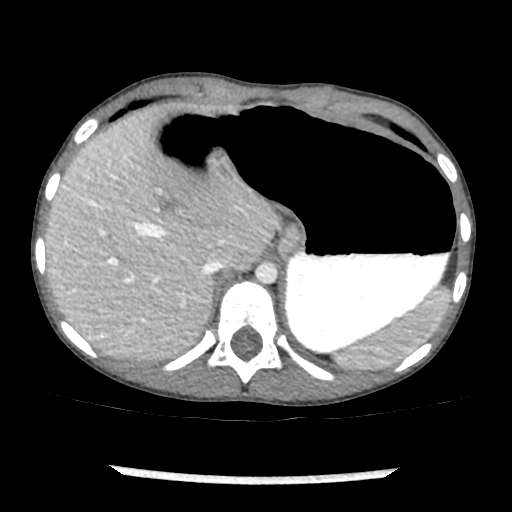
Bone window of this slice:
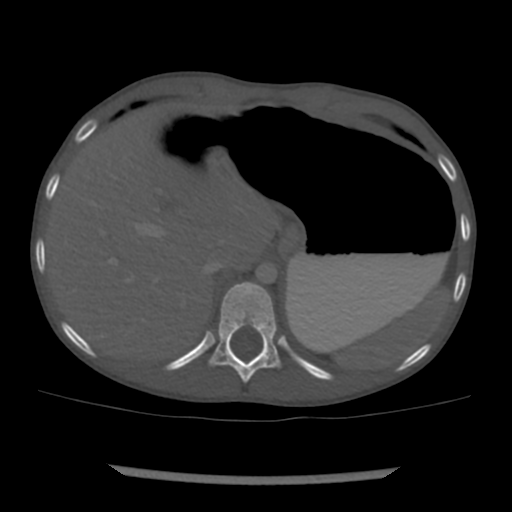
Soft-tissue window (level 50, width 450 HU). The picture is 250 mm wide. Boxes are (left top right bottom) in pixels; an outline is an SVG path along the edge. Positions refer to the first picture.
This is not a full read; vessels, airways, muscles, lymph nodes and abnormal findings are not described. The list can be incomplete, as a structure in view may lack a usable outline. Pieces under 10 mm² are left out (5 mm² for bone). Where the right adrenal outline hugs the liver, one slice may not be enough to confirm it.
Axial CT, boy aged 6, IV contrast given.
Anatomy:
| Structure | Location |
|---|---|
| Spinal canal | outline M243 327H250L256 330L262 342L261 349L258 353L250 358H243L238 356L230 346L232 335L238 329Z |
| Liver | outline M166 103L234 106L215 111L178 109L170 112L153 130L154 148L161 158L201 178L211 174L213 158L221 154L236 178L272 208L277 216V227L272 239L250 267L221 268L211 275L209 313L199 335L189 347L163 359H122L94 348L62 313L48 278L45 234L60 183L80 151L125 118Z |
| Spleen | outline M440 286L446 287L449 291V302L445 313L431 335L411 353L391 365L374 370H349L334 362L333 356L337 352L373 336L399 320Z |
| Stomach | outline M265 102L291 103L315 114L389 136L429 158L445 175L455 196L457 233L447 266L437 285L397 319L335 351L317 353L306 349L294 338L288 325L286 270L291 256L301 244L299 224L251 190L221 152L211 157L209 173L201 176L163 157L155 144L158 127L175 112L217 113Z |
| Pancreas | outline M288 223H292L297 226L299 229L300 239L299 243L289 253L287 259L284 261L280 257L278 252V244L283 230Z |
| Bones | (35 238 45 272); (45 174 60 200); outline M62 322H65L70 325L89 345L95 354L94 357L79 348L64 333L61 327Z; (74 119 97 143); outline M207 330H209L215 338V341L207 349L189 363L180 368L174 370H167L165 368L170 362L195 347L202 340Z; outline M242 282H252L261 286L271 299L276 324L272 341L280 361L279 367L257 369L246 382L230 365H210L208 362L220 342L218 325L223 297L231 287Z with a hole M246 323L259 332L263 343L261 351L246 363L237 357L230 347L232 334Z; outline M282 335L285 336V340L289 347L297 355L331 374L333 377L332 379L324 380L314 377L304 369L292 358L290 353L284 347L278 344V338Z; (396 344 430 371); (438 154 456 181); (453 272 466 301); (459 214 470 241) |
| Skin surface | outline M174 72H206L266 84L325 83L378 94L412 110L442 141L459 168L470 200L474 221L473 263L461 313L441 348L425 365L387 387L327 405L288 407L235 401L193 402L155 395L120 383L84 362L60 339L43 309L31 262L34 212L44 176L71 130L89 111L134 83Z |